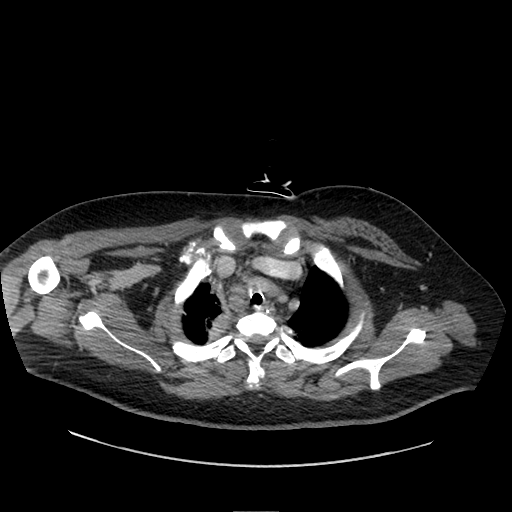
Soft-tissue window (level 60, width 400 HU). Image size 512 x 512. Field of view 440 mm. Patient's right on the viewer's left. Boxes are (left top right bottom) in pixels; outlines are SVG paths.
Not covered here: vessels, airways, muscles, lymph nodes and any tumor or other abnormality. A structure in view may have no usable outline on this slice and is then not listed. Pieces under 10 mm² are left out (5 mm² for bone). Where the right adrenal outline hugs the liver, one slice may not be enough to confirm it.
Pediatric CT, axial slice, 15-year-old boy, IV and oral contrast given.
Structures:
[{"structure": "right lung", "location": ["(182 284 219 343)"], "area": "10.3 cm²"},
{"structure": "spinal canal", "location": ["(248 335 265 349)"]},
{"structure": "esophagus", "location": ["(256 305 275 314)"], "area": "1.1 cm²"},
{"structure": "left lung", "location": ["outline M314 266L329 276L341 290L347 303V317L334 337L319 345L307 346L297 338L288 321L300 305V291L310 269Z"], "area": "23.2 cm²"},
{"structure": "bones", "location": ["(28 256 59 294)", "outline M90 311L95 312L99 316L105 328L117 340L147 355L157 364L159 370H157L146 357L118 342L104 329L98 326H94L88 330L85 329L80 322L79 318L80 316H83Z", "(173 336 234 362)", "outline M200 260H204L211 271L198 282L188 296L182 301L176 303V290L185 280L194 264Z", "outline M217 227H219L222 230L224 235L234 245V249L228 250L220 247L221 242L214 237V230Z", "outline M275 337L279 339L278 342L269 351L265 352L261 356L259 361V366L264 372L263 375L258 377L256 383L257 384L253 382H248L247 379L250 373L249 361L251 358L237 346L234 340L236 338H241L247 345L251 353L254 356L258 357L264 351L266 344Z", "(236 312 275 336)", "outline M274 221H281L285 224V226L279 232L275 239L271 238L261 231H253L249 236H246L243 232L242 227L245 224H257Z", "outline M360 323L361 327L359 331L347 347L336 358L329 361L323 363H315L295 358L293 362L288 363L276 354V350L279 345H282L288 352L291 351V349L281 338V331L305 348L323 349L332 346L349 335Z", "(284 237 299 254)", "outline M321 248H326L337 264L341 274V283L331 274L319 267L315 263V254Z", "outline M413 328H417L425 332L423 342L407 343L401 350L381 365L378 371L379 387L373 389L370 386V372L364 367L352 368L339 375H336L337 371L340 368L354 361L363 359H378L392 354L401 346L411 329Z"]},
{"structure": "skin surface", "location": ["outline M332 185L364 186L404 203L496 291L503 305L501 326L483 372L471 389L382 423L240 431L164 421L131 413L81 391L37 377L26 367L2 297L0 251L49 216L80 202L132 192H302Z"]}]